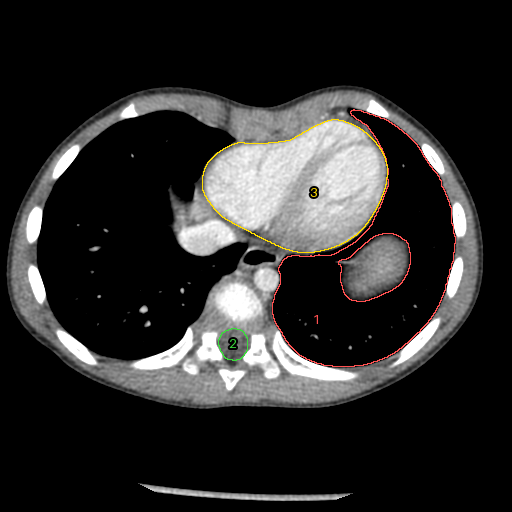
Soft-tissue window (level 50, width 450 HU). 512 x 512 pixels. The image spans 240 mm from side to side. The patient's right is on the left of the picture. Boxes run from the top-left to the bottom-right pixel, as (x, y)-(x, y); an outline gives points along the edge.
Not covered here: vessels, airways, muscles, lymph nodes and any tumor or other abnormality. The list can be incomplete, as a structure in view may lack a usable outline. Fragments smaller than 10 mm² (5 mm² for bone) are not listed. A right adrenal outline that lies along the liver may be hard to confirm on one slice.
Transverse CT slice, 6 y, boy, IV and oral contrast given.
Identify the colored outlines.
1: left lung
2: spinal canal
3: heart
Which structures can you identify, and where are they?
- Right lung: outline (163, 110) (183, 112) (232, 138) (205, 162) (192, 183) (189, 198) (180, 196) (170, 186) (167, 189) (171, 212) (168, 226) (175, 241) (187, 253) (200, 257) (211, 256) (233, 244) (242, 244) (245, 248) (235, 268) (210, 287) (201, 312) (176, 343) (145, 357) (111, 357) (92, 350) (71, 334) (50, 306) (38, 267) (42, 216) (54, 185) (87, 144) (122, 120)
- Heart: outline (331, 119) (343, 120) (366, 132) (381, 149) (387, 165) (385, 188) (375, 211) (365, 226) (347, 241) (314, 252) (285, 249) (225, 219) (207, 200) (202, 190) (203, 171) (207, 162) (223, 148) (237, 142) (289, 140)
- Spinal canal: (218, 328)-(247, 360)
- Esophagus: (240, 245)-(280, 268)
- Left lung: outline (353, 109) (388, 120) (417, 144) (441, 180) (451, 207) (455, 243) (445, 290) (435, 312) (420, 331) (397, 351) (377, 361) (332, 366) (306, 359) (288, 344) (274, 321) (272, 302) (280, 283) (278, 267) (284, 258) (337, 252) (354, 242) (369, 227) (380, 206) (388, 185) (386, 159) (368, 127) (351, 115) with a hole (383, 233) (395, 234) (408, 244) (410, 263) (407, 273) (397, 286) (387, 292) (364, 301) (352, 300) (343, 291) (338, 262)
- Bones: (26, 207)-(41, 242); (28, 265)-(45, 303); (52, 145)-(79, 178); outline (58, 330) (65, 332) (84, 346) (95, 360) (95, 363) (86, 363) (72, 353) (60, 341) (57, 334); (121, 104)-(137, 117); outline (189, 328) (192, 332) (192, 345) (185, 354) (173, 365) (155, 369) (140, 369) (136, 368) (133, 365) (134, 363) (140, 360) (160, 354) (172, 348) (184, 337); (184, 360)-(197, 374); (196, 332)-(222, 360); (216, 283)-(261, 321); (219, 369)-(244, 390); outline (253, 334) (263, 335) (265, 339) (265, 349) (279, 370) (279, 373) (275, 377) (266, 377) (264, 374) (265, 369) (260, 363) (257, 362) (251, 365) (243, 359) (244, 355) (251, 346) (251, 337); outline (277, 331) (279, 332) (284, 343) (301, 358) (320, 366) (350, 372) (355, 374) (355, 376) (347, 380) (320, 380) (316, 378) (292, 374) (281, 364) (274, 352) (273, 340); (366, 100)-(388, 117); outline (437, 318) (439, 319) (439, 323) (430, 338) (413, 355) (404, 361) (394, 365) (394, 363) (400, 357) (402, 350) (429, 323); (422, 144)-(444, 174); (447, 257)-(463, 297); (452, 202)-(466, 236)
- Skin surface: outline (331, 86) (354, 86) (372, 91) (422, 126) (455, 165) (477, 213) (483, 256) (477, 297) (461, 326) (423, 364) (377, 391) (336, 405) (311, 408) (182, 407) (138, 397) (83, 375) (38, 341) (21, 323) (12, 307) (4, 277) (12, 227) (19, 207) (44, 163) (87, 120) (126, 96) (153, 88) (191, 88) (247, 104) (267, 106)